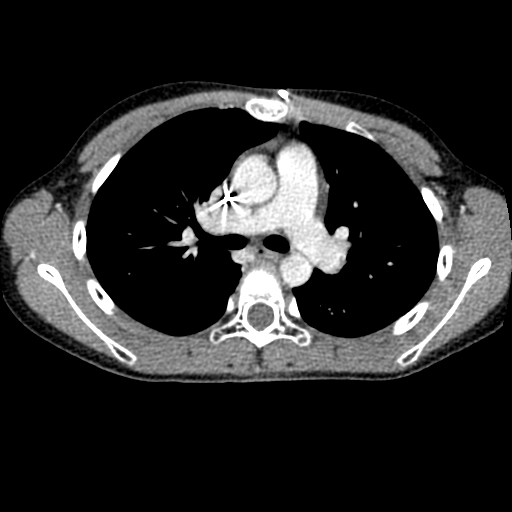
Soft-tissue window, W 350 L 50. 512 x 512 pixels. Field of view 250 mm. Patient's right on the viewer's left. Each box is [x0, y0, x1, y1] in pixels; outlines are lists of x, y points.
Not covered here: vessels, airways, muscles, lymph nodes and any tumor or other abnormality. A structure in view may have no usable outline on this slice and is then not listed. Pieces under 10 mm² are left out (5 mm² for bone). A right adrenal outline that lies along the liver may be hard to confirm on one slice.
CT, axial slice, girl aged 7, with intravenous and oral contrast.
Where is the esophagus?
At [247, 246, 277, 267].
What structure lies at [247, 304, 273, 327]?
Spinal canal.
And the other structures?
- Right lung: outline 208,107 239,108 257,120 278,124 279,130 271,139 243,152 209,197 194,205 195,217 206,232 213,235 238,234 245,238 246,243 231,253 231,258 240,266 241,276 227,300 223,315 201,331 175,336 132,318 102,287 86,254 87,218 98,189 132,146 170,118 with a hole 187,227 197,238 194,253 179,242
- Left lung: outline 302,122 349,132 375,143 407,176 435,223 438,252 435,273 427,289 406,312 387,325 363,335 334,335 310,325 300,314 293,291 303,285 315,270 330,275 338,273 347,262 352,246 347,226 340,225 333,231 326,226 330,184 317,154 301,136
- Bones: outline 41,264 47,264 57,270 67,293 83,315 102,334 130,352 133,355 133,359 131,361 124,363 114,353 106,342 81,318 63,292 40,275 38,272 38,267; [72, 223, 85, 256]; outline 91,281 97,283 109,297 111,301 111,307 109,311 107,312 103,310 92,298 88,290 88,284; [93, 157, 117, 189]; outline 251,269 265,272 274,277 283,299 284,315 304,334 306,339 303,343 298,345 280,337 263,345 257,345 241,335 221,339 215,336 218,328 227,326 236,317 244,276 with a hole 257,301 268,304 274,313 271,324 262,330 256,330 247,321 247,310; [246, 98, 287, 120]; [289, 301, 298, 315]; [350, 126, 369, 136]; outline 419,304 424,304 426,306 422,316 409,329 402,333 398,333 396,331 397,322; outline 483,258 488,259 490,262 487,272 477,279 467,289 451,315 426,341 417,355 410,361 403,361 401,359 403,355 424,341 444,319 462,291 470,269 477,261; [422, 189, 441, 218]; [438, 247, 452, 277]
- Skin surface: outline 187,80 255,87 347,90 382,98 419,117 457,156 498,186 510,209 510,301 497,328 477,343 425,369 396,379 252,383 135,380 82,361 30,331 1,298 1,214 25,186 51,168 88,125 109,107 144,89